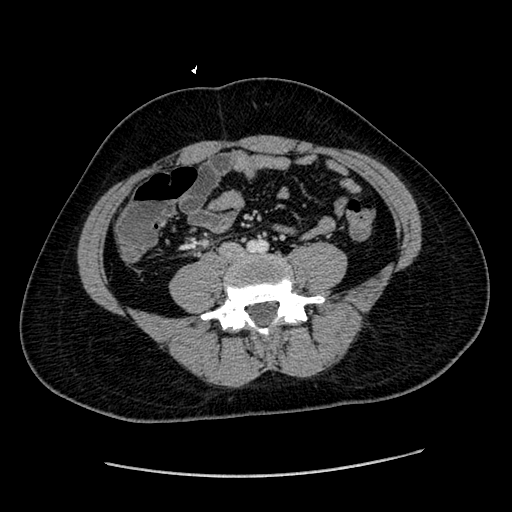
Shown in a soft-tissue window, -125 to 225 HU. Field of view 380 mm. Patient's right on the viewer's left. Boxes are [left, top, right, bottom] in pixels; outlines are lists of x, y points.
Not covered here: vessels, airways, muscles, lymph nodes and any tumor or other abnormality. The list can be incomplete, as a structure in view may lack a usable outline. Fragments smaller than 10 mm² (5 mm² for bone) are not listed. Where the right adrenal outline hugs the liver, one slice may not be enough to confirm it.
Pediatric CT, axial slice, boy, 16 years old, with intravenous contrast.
On this slice:
- Large bowel: outline 185,164 192,164 197,168 195,182 176,202 176,211 163,226 158,240 138,261 126,262 120,253 115,236 115,224 122,208 139,183 152,172 158,169 170,170; outline 351,199 357,200 368,208 373,206 376,210 376,213 371,222 370,235 366,240 361,242 354,240 349,234 348,221 345,214 345,207
- Small bowel: outline 231,150 242,150 251,156 259,154 282,157 291,159 293,162 285,169 257,168 252,177 236,168 228,171 206,203 213,208 218,208 218,205 212,203 213,200 234,188 241,193 243,205 226,231 212,233 203,227 189,223 189,217 181,209 180,202 198,182 202,164 216,154; outline 312,152 316,157 314,162 305,165 301,165 296,162 298,158; outline 336,199 344,200 345,208 335,227 328,233 325,233 312,239 306,241 301,239 303,233 311,229 323,216 330,211; outline 328,160 333,160 344,165 348,169 348,172 346,174 343,174 332,170 327,164; outline 344,179 349,179 358,184 361,187 361,191 358,194 353,194 344,189 340,185 341,181
- Bone: outline 284,280 291,283 290,291 293,294 306,298 315,296 323,298 323,301 319,303 307,302 303,305 305,320 286,321 284,316 277,314 280,303 275,299 249,303 244,306 244,310 253,322 251,326 245,320 244,324 239,328 235,329 231,326 224,328 217,317 207,319 201,317 203,314 219,309 230,298 227,292 228,288 243,289 248,286 261,284 273,286; [260, 329, 267, 333]
- Body surface (skin): outline 248,78 292,80 330,94 411,155 442,185 473,229 487,265 489,301 476,338 445,372 428,384 404,395 371,403 177,423 134,423 106,417 57,395 38,379 26,360 20,340 20,312 34,264 68,197 108,134 138,107 176,90 221,86